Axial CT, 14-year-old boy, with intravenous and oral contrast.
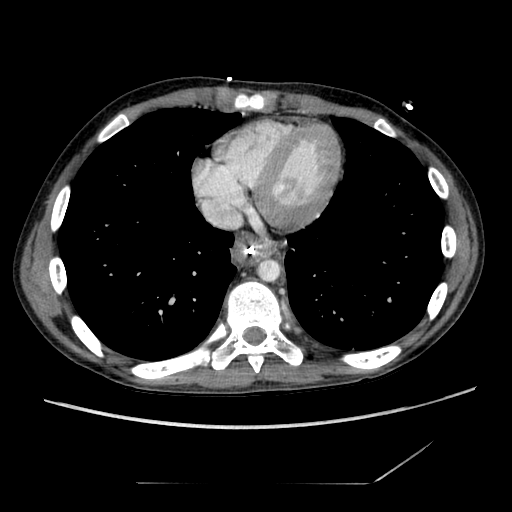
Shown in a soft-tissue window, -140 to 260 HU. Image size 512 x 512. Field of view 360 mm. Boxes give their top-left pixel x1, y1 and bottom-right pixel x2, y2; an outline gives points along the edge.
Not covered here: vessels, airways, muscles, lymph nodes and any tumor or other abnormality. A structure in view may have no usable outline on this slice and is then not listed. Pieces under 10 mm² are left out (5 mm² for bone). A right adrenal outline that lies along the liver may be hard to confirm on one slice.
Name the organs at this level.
Right lung, heart, esophagus, spinal canal and left lung.
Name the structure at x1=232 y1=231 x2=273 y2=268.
Esophagus.
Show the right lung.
Outline [167, 108, 196, 108, 239, 115, 232, 126, 203, 145, 189, 168, 193, 205, 211, 227, 229, 232, 233, 237, 227, 250, 235, 272, 225, 288, 213, 324, 196, 345, 164, 359, 143, 359, 107, 345, 78, 312, 70, 296, 58, 238, 72, 185, 89, 156, 143, 116] with a hole [173, 293, 176, 302, 169, 306, 167, 301] with a hole [160, 307, 164, 310, 163, 323, 157, 313].
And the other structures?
Heart: outline [261, 120, 277, 120, 295, 126, 322, 122, 330, 129, 339, 147, 339, 171, 327, 203, 308, 224, 295, 231, 273, 226, 255, 212, 252, 203, 248, 205, 245, 220, 240, 226, 224, 229, 210, 223, 196, 201, 192, 180, 196, 162, 199, 159, 213, 161, 216, 146, 227, 135]
Spinal canal: x1=245 y1=327 x2=264 y2=344
Left lung: outline [335, 118, 364, 124, 406, 148, 421, 165, 441, 205, 443, 217, 439, 236, 441, 272, 423, 314, 396, 339, 367, 349, 357, 349, 353, 345, 345, 349, 319, 341, 302, 326, 288, 296, 285, 260, 290, 251, 296, 250, 289, 239, 322, 215, 344, 180, 346, 144, 333, 123]
Skeleton: x1=49 y1=258 x2=66 y2=293; outline [66, 187, 69, 190, 69, 196, 65, 212, 60, 224, 53, 230, 51, 226, 51, 216, 54, 203, 58, 194]; outline [75, 316, 78, 317, 86, 325, 99, 342, 102, 354, 100, 356, 94, 353, 78, 337, 74, 331, 72, 326, 72, 318]; outline [121, 114, 123, 114, 127, 118, 128, 123, 103, 141, 99, 141, 99, 132, 107, 124, 109, 124, 117, 116]; outline [201, 348, 208, 352, 209, 360, 207, 362, 194, 365, 187, 369, 171, 373, 161, 378, 142, 378, 133, 373, 132, 371, 133, 368, 140, 364, 170, 360, 190, 354]; x1=208 y1=324 x2=226 y2=341; outline [247, 282, 263, 285, 274, 296, 281, 319, 278, 328, 302, 354, 298, 365, 292, 365, 276, 353, 267, 351, 259, 354, 263, 361, 257, 372, 248, 360, 251, 355, 249, 353, 238, 354, 223, 369, 217, 370, 212, 366, 212, 354, 232, 331, 228, 323, 230, 295, 234, 289] with a hole [254, 325, 263, 328, 267, 334, 266, 338, 256, 346, 249, 344, 242, 337, 243, 331]; x1=235 y1=95 x2=263 y2=108; x1=344 y1=346 x2=400 y2=369; outline [377, 118, 384, 119, 388, 123, 394, 134, 389, 135, 374, 127, 372, 123]; outline [442, 283, 444, 283, 447, 287, 445, 298, 438, 312, 434, 317, 430, 318, 430, 314, 428, 312, 428, 304, 434, 291]; outline [431, 163, 436, 166, 447, 184, 448, 191, 446, 197, 440, 196, 435, 191, 430, 182, 429, 167]; x1=442 y1=226 x2=456 y2=256
Outer skin contour: outline [187, 76, 231, 78, 255, 83, 308, 82, 350, 90, 403, 112, 433, 140, 469, 184, 479, 208, 485, 242, 483, 266, 475, 289, 449, 329, 407, 365, 378, 379, 330, 389, 262, 391, 231, 397, 164, 395, 122, 387, 81, 368, 58, 352, 29, 318, 14, 286, 14, 254, 32, 204, 64, 148, 105, 106, 141, 86]